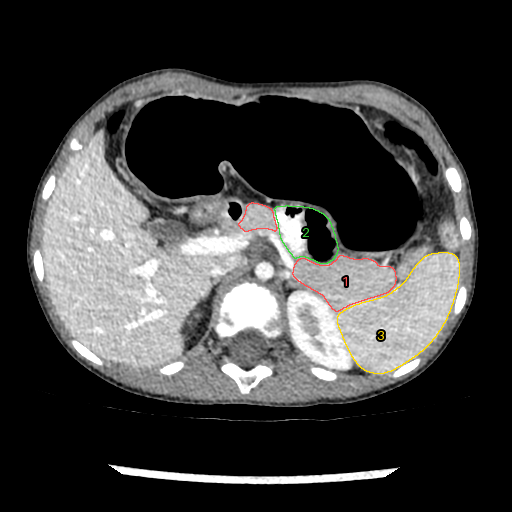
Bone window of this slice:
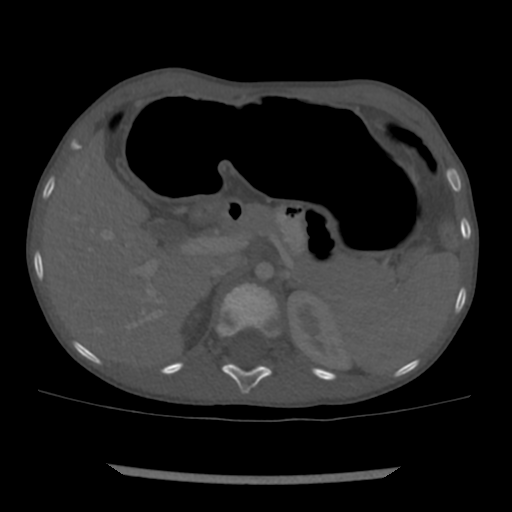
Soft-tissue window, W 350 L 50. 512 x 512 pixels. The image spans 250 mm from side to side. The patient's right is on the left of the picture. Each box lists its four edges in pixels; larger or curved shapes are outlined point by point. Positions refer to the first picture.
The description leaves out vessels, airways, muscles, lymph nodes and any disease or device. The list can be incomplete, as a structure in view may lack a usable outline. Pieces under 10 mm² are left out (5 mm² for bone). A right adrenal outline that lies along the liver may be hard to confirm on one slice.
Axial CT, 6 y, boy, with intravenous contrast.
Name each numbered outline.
1: pancreas
2: small intestine
3: spleen
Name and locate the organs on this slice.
Liver at outline (102, 129) (103, 156) (108, 168) (149, 212) (142, 224) (144, 231) (160, 246) (175, 248) (182, 254) (224, 254) (210, 266) (209, 279) (200, 299) (182, 320) (182, 351) (175, 358) (161, 363) (130, 365) (96, 354) (67, 328) (48, 290) (42, 236) (50, 199) (67, 164); 55.9 cm². The large intestine is at left=104, top=105, right=129, bottom=141; outline (387, 116) (395, 118) (408, 125) (429, 143) (437, 155) (441, 166) (439, 182) (435, 181) (426, 172) (420, 161) (414, 155) (398, 149) (383, 140) (380, 135) (379, 125) (381, 120); left=406, top=244, right=433, bottom=265; left=437, top=214, right=459, bottom=251; 7.9 cm². Stomach: outline (167, 93) (191, 93) (228, 102) (265, 93) (291, 93) (356, 108) (374, 135) (405, 164) (419, 183) (425, 203) (422, 227) (392, 253) (359, 255) (340, 245) (331, 219) (320, 209) (266, 198) (229, 171) (226, 172) (225, 189) (212, 197) (168, 201) (152, 195) (127, 170) (122, 145) (136, 110) (146, 101); 73.2 cm². Gallbladder at left=146, top=218, right=187, bottom=244; 2.1 cm². The right kidney is at left=188, top=310, right=201, bottom=328. The duodenum is at left=189, top=197, right=243, bottom=226; 3.1 cm². Right adrenal gland at left=203, top=279, right=216, bottom=301. The spinal canal is at left=230, top=330, right=266, bottom=365. The pancreas is at left=238, top=202, right=277, bottom=231; outline (339, 255) (354, 259) (368, 258) (380, 266) (392, 267) (396, 276) (394, 286) (386, 293) (335, 311) (321, 294) (298, 281) (292, 272) (294, 264) (300, 258) (316, 264) (328, 265); 10.8 cm². The small intestine is at outline (285, 205) (313, 208) (329, 219) (338, 247) (337, 253) (332, 260) (327, 263) (319, 263) (304, 256) (296, 258) (292, 256) (280, 238) (274, 210) (276, 206); 6.6 cm². Left adrenal gland: left=286, top=280, right=302, bottom=289. Left kidney: outline (300, 290) (315, 294) (332, 311) (337, 330) (351, 362) (347, 369) (334, 369) (313, 361) (294, 342) (288, 324) (287, 301) (293, 292); 7.9 cm². The spleen is at outline (438, 252) (452, 253) (459, 262) (457, 289) (441, 329) (422, 351) (395, 369) (384, 373) (364, 370) (353, 359) (344, 342) (337, 324) (338, 314) (355, 304) (390, 293) (424, 256); 20.6 cm². Bones at left=33, top=251, right=43, bottom=280; left=42, top=176, right=55, bottom=199; left=70, top=139, right=81, bottom=149; left=72, top=340, right=101, bottom=364; left=160, top=362, right=183, bottom=374; left=216, top=283, right=278, bottom=336; outline (227, 363) (232, 363) (246, 372) (252, 370) (259, 365) (263, 365) (268, 367) (271, 370) (271, 373) (268, 376) (262, 378) (256, 385) (251, 387) (247, 393) (243, 393) (236, 382) (222, 370) (222, 366); left=312, top=367, right=336, bottom=380; left=394, top=359, right=419, bottom=377; left=445, top=168, right=461, bottom=191; left=454, top=287, right=466, bottom=313; left=459, top=217, right=471, bottom=239. Skin surface: outline (162, 69) (185, 69) (223, 80) (255, 84) (369, 80) (404, 92) (428, 111) (467, 177) (477, 226) (477, 267) (469, 307) (448, 344) (427, 368) (389, 391) (352, 403) (300, 408) (188, 405) (150, 399) (121, 389) (91, 372) (65, 349) (42, 311) (28, 268) (28, 224) (36, 189) (58, 145) (85, 110) (121, 82).